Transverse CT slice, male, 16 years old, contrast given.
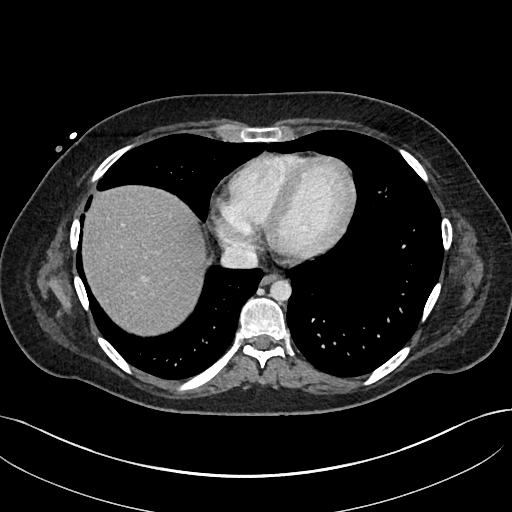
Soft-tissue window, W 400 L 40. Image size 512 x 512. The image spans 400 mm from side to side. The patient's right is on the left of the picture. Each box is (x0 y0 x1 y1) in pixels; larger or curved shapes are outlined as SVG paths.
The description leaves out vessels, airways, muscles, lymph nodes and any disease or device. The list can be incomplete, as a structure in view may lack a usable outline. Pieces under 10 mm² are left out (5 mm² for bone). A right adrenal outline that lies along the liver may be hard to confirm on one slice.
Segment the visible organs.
Spinal canal: (255 335 269 349). Right lung at (79 265 82 274); outline M214 266L228 270L257 268L262 275L254 293L239 310L237 326L229 344L198 373L178 379L149 373L127 361L98 328L90 307V295L105 315L127 334L156 338L173 332L194 313L206 275Z; outline M173 134H192L233 144L263 143L264 149L218 181L209 196L207 215L203 220L175 193L161 187L143 183H125L106 189L98 187L108 169L127 152Z; 89.4 cm². Left lung at outline M323 130L355 132L392 148L426 186L441 220V268L415 330L388 359L360 375H334L319 369L294 342L286 319L292 295V280L287 273L324 255L340 240L354 215L358 194L351 167L339 157L314 149L283 153L270 151L265 146L297 140Z; 150.7 cm². Heart: outline M265 151L280 154L312 151L337 158L349 168L355 189L349 222L336 243L318 257L290 268L233 261L218 243L209 224L211 197L218 184Z; 83.9 cm². Esophagus at (260 274 281 285). Liver: outline M127 185L157 188L178 198L199 219L209 243L211 260L205 269L195 304L179 324L157 335H137L118 325L99 303L83 266V227L92 200L101 192Z; 92.6 cm². The bones are at (70 220 79 248); outline M76 277H78L83 284L85 294L87 297V308H85L82 305L76 291L74 285V279Z; outline M128 146L129 147L99 177L93 179L97 169L108 157L115 152Z; outline M99 338L105 340L118 353L127 364L129 372L122 369L104 351L98 341Z; outline M262 298L275 303L281 311L283 326L287 334L286 337L293 354L289 352L285 336L276 339L267 333H260L250 337H242L237 341L238 346L236 350L215 375L196 387L181 389L184 384L211 367L232 348L236 341L237 334L242 328L241 317L245 305L250 300Z; (241 128 283 141); outline M247 345L263 352L275 349L279 346L283 350L284 354L282 356H270L265 361L262 367L260 365L259 360L256 357L244 353L243 349Z; outline M404 348H408V352L397 366L377 380L371 383H366L376 369Z; outline M401 150L408 153L418 162L425 172L426 179L419 175L411 166L405 159Z; outline M437 284L440 285L439 293L428 314L423 319L424 308L428 298Z; (442 219 452 248). Skin surface at outline M273 92H346L389 102L426 120L457 149L511 229L510 320L493 350L462 371L430 373L368 403L306 415H201L162 411L133 403L77 379L53 375L31 361L1 316L0 251L18 215L49 169L88 131L131 106L187 94Z.